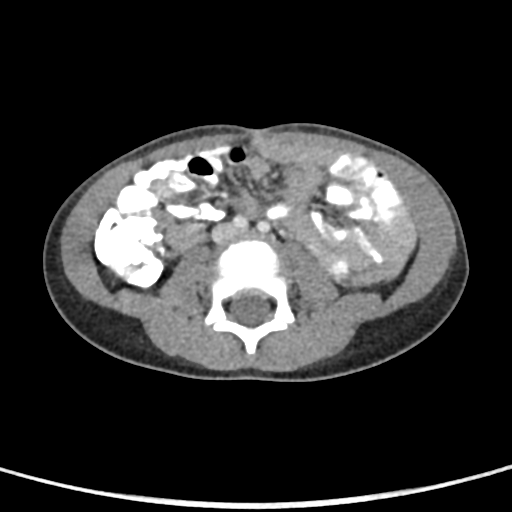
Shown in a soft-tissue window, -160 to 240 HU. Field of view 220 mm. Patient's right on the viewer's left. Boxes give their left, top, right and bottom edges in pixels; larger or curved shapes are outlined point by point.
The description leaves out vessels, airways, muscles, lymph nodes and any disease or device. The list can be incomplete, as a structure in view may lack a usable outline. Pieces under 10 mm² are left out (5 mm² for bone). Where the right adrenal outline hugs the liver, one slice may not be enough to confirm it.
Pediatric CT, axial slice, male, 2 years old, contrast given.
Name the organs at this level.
Large intestine and small intestine.
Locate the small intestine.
Outline (260, 138) (343, 150) (367, 158) (381, 168) (402, 195) (415, 226) (415, 245) (402, 266) (398, 268) (389, 264) (355, 271) (350, 276) (350, 284) (343, 286) (284, 225) (271, 218) (250, 219) (229, 206) (225, 207) (223, 219) (200, 222) (209, 233) (209, 240) (169, 258) (165, 254) (165, 238) (154, 209) (147, 206) (122, 210) (117, 204) (118, 195) (125, 186) (133, 184) (147, 190) (155, 180) (165, 181) (173, 173) (183, 173) (188, 168) (185, 157) (188, 155) with a hole (222, 154) (229, 164) (244, 165) (254, 180) (269, 172) (269, 160) (289, 165) (287, 187) (274, 192) (284, 199) (263, 208) (241, 185) (238, 188) (240, 197) (217, 200) (215, 207) (207, 201) (191, 206) (186, 195) (199, 188) (195, 183) (197, 179) (204, 179) (210, 187) (219, 182) (218, 177) (223, 170) (219, 157) with a hole (320, 185) (326, 188) (326, 199) (337, 207) (346, 224) (328, 223) (318, 211) (307, 208) (309, 197).
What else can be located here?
- Large intestine: outline (113, 205) (121, 212) (150, 208) (155, 213) (163, 237) (164, 266) (158, 279) (148, 287) (124, 281) (96, 257) (95, 232) (102, 215); outline (171, 159) (178, 159) (184, 161) (187, 165) (185, 170) (182, 172) (173, 171) (165, 179) (154, 179) (148, 188) (142, 187) (134, 182) (134, 176) (140, 170) (147, 170) (158, 162); left=352, top=267, right=398, bottom=286
- Bones: outline (253, 240) (266, 243) (276, 256) (275, 275) (285, 284) (287, 304) (293, 321) (288, 323) (285, 329) (270, 331) (262, 336) (255, 344) (254, 352) (248, 353) (239, 336) (230, 331) (217, 331) (213, 328) (214, 325) (207, 324) (205, 319) (213, 305) (213, 285) (221, 277) (221, 255) (232, 244) with a hole (244, 287) (257, 287) (276, 298) (278, 306) (271, 321) (255, 329) (248, 329) (225, 318) (220, 301)
- Skin surface: outline (284, 123) (332, 126) (386, 144) (421, 165) (445, 191) (461, 225) (468, 270) (456, 305) (436, 330) (407, 351) (373, 367) (316, 381) (282, 382) (197, 379) (149, 369) (100, 350) (70, 327) (48, 292) (43, 252) (56, 212) (82, 182) (119, 156) (172, 132) (214, 124) (259, 127)